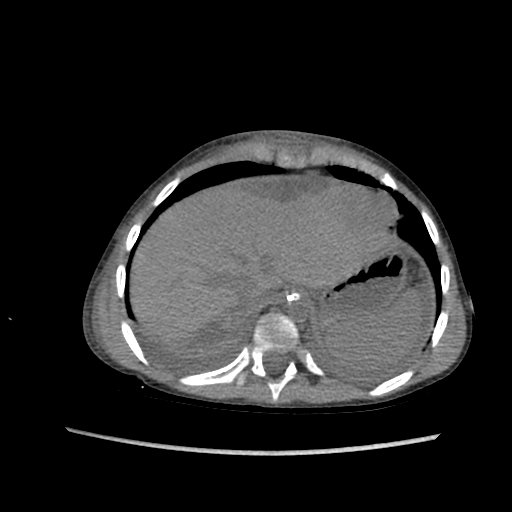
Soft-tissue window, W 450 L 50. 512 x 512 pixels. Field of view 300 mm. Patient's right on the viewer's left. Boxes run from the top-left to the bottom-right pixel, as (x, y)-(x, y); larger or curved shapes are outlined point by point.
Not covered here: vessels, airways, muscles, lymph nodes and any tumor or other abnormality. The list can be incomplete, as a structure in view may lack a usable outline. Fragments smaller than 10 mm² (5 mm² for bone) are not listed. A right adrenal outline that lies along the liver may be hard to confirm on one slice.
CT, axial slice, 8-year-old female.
Outlined structures:
[{"structure": "liver", "location": ["outline (220, 185) (238, 186) (258, 196) (286, 202) (299, 200) (320, 188) (337, 186) (343, 194) (343, 214) (349, 227) (357, 234) (381, 232) (394, 244) (328, 285) (309, 288) (277, 284) (256, 295) (234, 301) (179, 341) (158, 341) (141, 328) (132, 307) (134, 256) (146, 232) (162, 214) (182, 200)"]},
{"structure": "right lung", "location": ["outline (245, 161) (275, 167) (280, 169) (280, 171) (237, 177) (199, 189) (169, 205) (146, 227) (147, 222) (155, 210) (177, 186) (187, 178) (213, 166) (229, 162)"]},
{"structure": "vertebral canal", "location": ["(263, 351)-(286, 374)"]},
{"structure": "esophagus", "location": ["(279, 289)-(311, 305)"]},
{"structure": "stomach", "location": ["outline (393, 249) (402, 250) (408, 263) (407, 278) (401, 290) (373, 313) (322, 326) (317, 314) (319, 295) (349, 274)"]},
{"structure": "spleen", "location": ["outline (411, 286) (418, 288) (423, 296) (424, 322) (419, 340) (407, 359) (395, 371) (378, 380) (358, 379) (342, 371) (326, 349) (324, 330) (380, 312)"]},
{"structure": "left lung", "location": ["outline (331, 166) (344, 166) (346, 168) (352, 168) (356, 172) (370, 176) (376, 181) (377, 185) (365, 185) (363, 183) (341, 179) (330, 171) (329, 168)", "outline (394, 193) (400, 194) (419, 213) (425, 225) (425, 229) (433, 244) (435, 255) (439, 263) (439, 279) (437, 286) (430, 267) (423, 255) (411, 243) (401, 237) (398, 232) (398, 225) (403, 220) (404, 214) (400, 212) (398, 202) (393, 195)"]},
{"structure": "heart", "location": ["(344, 185)-(396, 232)"]},
{"structure": "bone", "location": ["(116, 265)-(125, 296)", "outline (123, 323) (127, 324) (132, 331) (146, 363) (143, 362) (133, 352) (125, 340) (121, 327)", "(126, 225)-(139, 249)", "outline (176, 179) (178, 181) (169, 194) (160, 202) (154, 204) (160, 192) (169, 183)", "outline (245, 348) (247, 349) (248, 353) (247, 363) (231, 381) (201, 385) (190, 385) (182, 381) (182, 379) (189, 376) (217, 370) (230, 364)", "(252, 344)-(268, 375)", "outline (291, 363) (293, 363) (296, 371) (293, 376) (284, 384) (275, 399) (273, 397) (272, 390) (269, 385) (279, 384) (285, 377) (286, 370)", "(283, 319)-(296, 335)", "(306, 354)-(321, 374)", "outline (405, 372) (411, 372) (411, 375) (401, 385) (378, 395) (373, 395) (370, 393) (384, 382)", "(382, 174)-(395, 187)", "(423, 212)-(438, 243)", "(432, 312)-(447, 345)", "(441, 266)-(449, 292)"]},
{"structure": "body surface (skin)", "location": ["outline (252, 130) (311, 132) (364, 146) (396, 166) (429, 201) (447, 233) (473, 306) (469, 344) (459, 364) (446, 377) (414, 393) (374, 405) (335, 409) (268, 409) (208, 403) (157, 391) (111, 367) (90, 348) (82, 325) (86, 292) (112, 235) (130, 207) (169, 168) (199, 146) (223, 136)"]}]